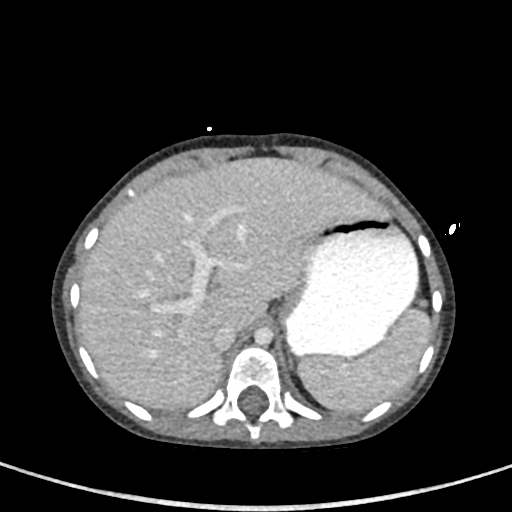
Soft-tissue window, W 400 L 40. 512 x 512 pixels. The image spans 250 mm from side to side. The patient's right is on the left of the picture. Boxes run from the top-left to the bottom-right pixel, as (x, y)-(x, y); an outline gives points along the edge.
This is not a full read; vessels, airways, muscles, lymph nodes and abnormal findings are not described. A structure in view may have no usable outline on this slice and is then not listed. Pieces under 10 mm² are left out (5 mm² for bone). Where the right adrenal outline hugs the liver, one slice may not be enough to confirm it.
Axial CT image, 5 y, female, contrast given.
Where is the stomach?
Outline (363, 218) (389, 219) (406, 236) (418, 265) (415, 295) (385, 336) (364, 353) (354, 357) (319, 353) (295, 355) (285, 337) (280, 310) (286, 298) (301, 283) (304, 250) (320, 228).
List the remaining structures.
- Spinal canal: (238, 386)-(268, 416)
- Liver: outline (254, 157) (296, 160) (336, 174) (372, 194) (387, 208) (390, 217) (342, 219) (314, 230) (301, 252) (299, 284) (272, 299) (265, 313) (225, 349) (219, 385) (207, 400) (189, 408) (166, 409) (125, 397) (101, 377) (82, 336) (82, 283) (100, 234) (122, 207) (152, 186) (215, 164)
- Spleen: outline (408, 309) (425, 313) (430, 321) (430, 330) (415, 368) (396, 391) (374, 405) (354, 412) (330, 409) (309, 392) (296, 371) (304, 358) (311, 355) (359, 357) (376, 347); (416, 298)-(428, 309)
- Left adrenal gland: (287, 350)-(293, 370)
- Bones: (70, 286)-(79, 304); (80, 350)-(95, 375); (86, 230)-(97, 246); (127, 403)-(149, 419); outline (252, 347) (260, 348) (273, 358) (279, 382) (280, 400) (283, 402) (289, 395) (301, 405) (314, 411) (318, 415) (316, 419) (287, 408) (286, 411) (291, 419) (287, 426) (283, 427) (273, 419) (263, 421) (261, 416) (270, 404) (267, 394) (256, 383) (246, 386) (237, 397) (237, 407) (243, 415) (242, 419) (230, 418) (222, 424) (217, 423) (214, 417) (222, 406) (220, 404) (202, 415) (196, 417) (190, 415) (195, 408) (210, 400) (217, 392) (221, 392) (224, 396) (227, 394) (228, 381) (236, 357); (248, 426)-(259, 438); (366, 403)-(388, 419); (418, 237)-(429, 254); (420, 349)-(432, 369); (432, 293)-(441, 309)
- Skin surface: outline (272, 133) (313, 136) (353, 150) (378, 167) (426, 221) (447, 261) (455, 298) (453, 332) (443, 363) (429, 389) (408, 413) (382, 432) (353, 442) (295, 448) (236, 448) (182, 444) (135, 435) (111, 420) (93, 403) (66, 361) (54, 327) (51, 300) (60, 258) (93, 206) (126, 172) (150, 154) (199, 136)